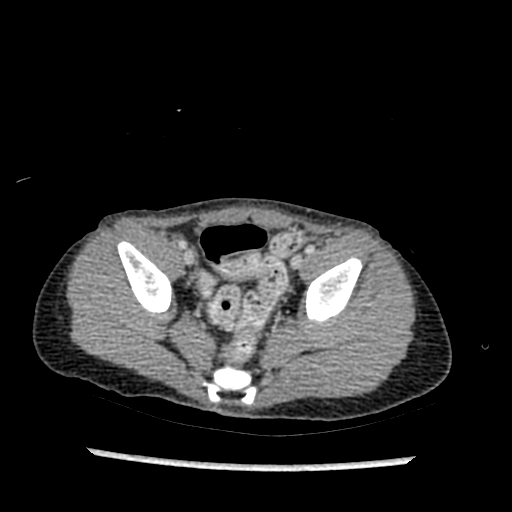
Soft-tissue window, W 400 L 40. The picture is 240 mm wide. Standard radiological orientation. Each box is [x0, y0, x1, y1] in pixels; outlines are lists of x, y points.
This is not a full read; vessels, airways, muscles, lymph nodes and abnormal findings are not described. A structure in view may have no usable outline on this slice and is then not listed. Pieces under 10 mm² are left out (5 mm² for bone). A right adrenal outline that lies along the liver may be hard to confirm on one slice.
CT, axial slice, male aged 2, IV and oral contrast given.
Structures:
[{"structure": "rectum", "location": ["[220, 342, 248, 366]"], "area": "about 1.1 cm² on this slice"},
{"structure": "skeleton", "location": ["outline 122,242 127,242 132,245 168,279 171,288 171,297 169,305 164,311 150,311 138,301 132,290 118,251 118,245", "outline 226,368 245,372 249,375 249,383 237,389 225,388 218,385 218,389 215,393 219,399 217,401 213,401 210,399 208,395 208,386 204,383 213,384 216,386 217,384 214,381 214,373 218,370", "[242, 387, 255, 403]", "[306, 258, 361, 321]"]},
{"structure": "outer skin contour", "location": ["outline 219,198 288,202 352,218 377,231 412,265 439,308 451,349 449,368 442,381 411,401 356,419 252,420 217,415 160,399 119,395 61,375 43,362 34,345 32,332 36,302 50,272 76,241 117,212 167,208"]}]